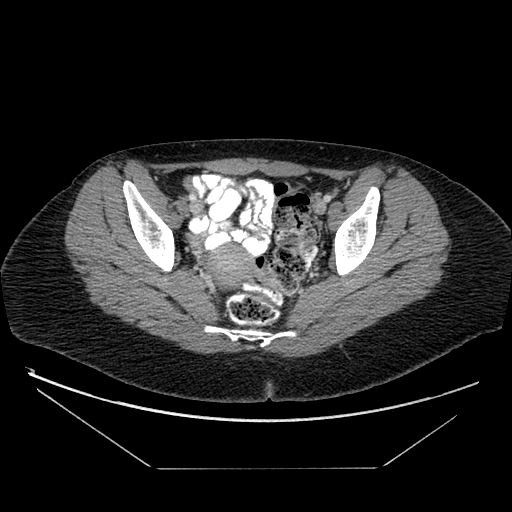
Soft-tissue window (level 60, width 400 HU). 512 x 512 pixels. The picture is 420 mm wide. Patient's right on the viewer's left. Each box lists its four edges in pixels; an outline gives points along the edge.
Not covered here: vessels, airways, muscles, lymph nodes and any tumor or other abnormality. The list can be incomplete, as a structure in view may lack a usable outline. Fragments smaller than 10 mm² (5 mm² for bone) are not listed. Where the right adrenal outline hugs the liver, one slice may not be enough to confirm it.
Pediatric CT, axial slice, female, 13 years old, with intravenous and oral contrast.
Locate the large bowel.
Outline (279, 181) (311, 189) (318, 198) (313, 210) (321, 215) (315, 259) (299, 288) (292, 295) (284, 296) (280, 306) (265, 295) (242, 287) (253, 277) (257, 258) (275, 247) (272, 187).
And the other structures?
- Small bowel: outline (194, 173) (216, 173) (241, 180) (257, 178) (272, 184) (273, 231) (271, 244) (266, 251) (254, 255) (232, 239) (207, 249) (190, 239) (187, 232) (190, 219) (208, 210) (206, 202) (182, 183) (184, 176)
- Rectum: left=226, top=291, right=281, bottom=326
- Uterus with cervix: left=208, top=243, right=254, bottom=289
- Bone: outline (125, 181) (132, 183) (136, 187) (146, 203) (172, 232) (174, 261) (169, 271) (162, 269) (149, 258) (134, 234) (123, 192); outline (207, 326) (221, 328) (225, 330) (259, 331) (271, 335) (289, 331) (295, 334) (275, 337) (271, 339) (269, 343) (262, 346) (261, 344) (264, 341) (262, 338) (250, 340) (238, 337) (233, 340) (223, 332) (205, 331); outline (372, 187) (376, 188) (379, 192) (373, 245) (365, 258) (356, 267) (346, 274) (341, 275) (338, 273) (335, 263) (334, 242) (336, 232) (342, 223) (361, 206)
- Body surface (skin): outline (219, 138) (288, 138) (385, 150) (425, 164) (467, 187) (492, 207) (510, 228) (510, 289) (501, 323) (495, 330) (407, 375) (358, 393) (319, 401) (230, 402) (224, 405) (177, 399) (128, 385) (58, 353) (26, 343) (14, 334) (2, 295) (1, 260) (23, 227) (52, 197) (91, 163) (113, 152) (162, 142)